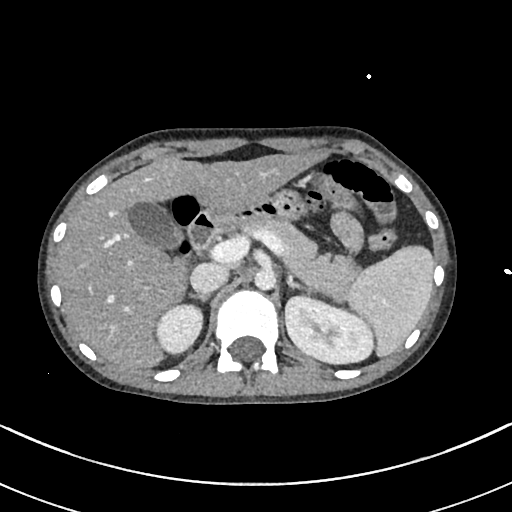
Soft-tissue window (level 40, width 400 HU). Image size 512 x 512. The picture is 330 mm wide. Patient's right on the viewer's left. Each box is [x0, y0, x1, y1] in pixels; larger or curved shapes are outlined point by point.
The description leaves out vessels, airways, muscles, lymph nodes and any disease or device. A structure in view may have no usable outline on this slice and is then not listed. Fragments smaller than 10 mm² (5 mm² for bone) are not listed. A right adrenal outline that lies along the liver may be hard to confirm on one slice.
Axial CT image, 5-year-old boy, with contrast.
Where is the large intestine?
Outline 184,194 192,195 195,197 199,202 201,208 193,217 189,224 186,227 182,228 175,222 172,216 171,202 175,197; [177, 239, 192, 255]; outline 316,172 324,174 329,177 337,186 348,191 355,198 359,205 360,213 342,207 332,207 329,201 326,203 326,207 323,210 317,212 312,211 306,205 305,193 310,187 309,181 312,175; outline 384,228 393,229 396,232 398,238 387,249 372,250 368,244 368,238 370,236 378,234.
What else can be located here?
- Spinal canal: outline 243,337 254,338 260,342 263,351 257,358 251,360 243,360 233,355 231,351 233,343 236,340
- Liver: outline 306,153 327,155 263,196 239,207 213,212 189,192 163,200 141,198 127,205 125,224 137,238 172,260 181,259 188,264 183,295 164,309 153,325 151,334 162,354 160,361 150,366 117,363 100,354 77,332 64,307 57,258 70,218 84,201 125,176 163,160 204,165
- Gallbladder: outline 137,201 152,202 160,206 166,212 171,221 181,232 182,236 178,244 167,248 155,247 141,239 131,230 126,219 126,212 128,207
- Spleen: outline 406,246 422,246 431,254 433,267 430,294 408,335 391,352 378,356 374,330 350,306 348,293 360,272
- Stomach: outline 286,189 293,190 299,195 307,210 306,214 296,219 276,217 255,218 229,226 218,223 215,218 216,215 248,206
- Pancreas: outline 261,219 279,219 291,224 317,245 317,256 329,253 332,259 338,255 356,262 360,269 349,285 345,299 338,301 311,288 297,277 287,266 284,245 274,233 259,229 243,232 240,229 240,226 248,222
- Duodenum: outline 203,211 206,211 210,215 218,226 219,230 205,248 197,250 193,247 190,241 188,235 188,228 195,218
- Small intestine: outline 335,158 356,160 385,178 393,191 396,202 396,216 393,221 384,225 379,224 368,206 359,196 337,183 330,175 322,171 323,164; outline 339,210 349,212 361,225 363,230 364,242 361,249 356,252 353,252 346,247 332,231 330,225 330,218 333,213
- Right adrenal gland: [188, 293, 209, 301]
- Left adrenal gland: [286, 278, 309, 292]
- Right kidney: outline 181,304 193,305 200,309 202,313 201,328 197,337 186,349 178,353 171,353 161,347 157,338 157,325 160,318 169,309
- Left kidney: outline 296,295 312,298 359,317 373,334 370,353 365,358 348,364 329,363 304,353 293,342 286,325 286,303
- Bones: [51, 285, 61, 305]; [53, 223, 66, 241]; [79, 344, 96, 360]; [86, 175, 107, 194]; [155, 369, 179, 381]; outline 240,291 258,293 273,305 277,323 277,337 273,345 277,367 275,373 261,367 262,356 267,349 263,342 253,335 237,337 226,347 232,360 241,367 236,371 221,372 218,370 222,347 222,341 216,334 218,313 224,302; [335, 370, 359, 378]; [395, 175, 411, 191]; [405, 330, 419, 348]; [425, 211, 438, 228]; [433, 266, 443, 285]
- Skin surface: outline 296,126 343,126 370,135 407,165 441,204 453,233 457,273 449,315 428,351 410,369 383,385 338,399 308,403 183,403 111,389 80,370 61,349 48,326 37,282 38,256 44,231 54,210 74,183 103,158 150,132 170,128